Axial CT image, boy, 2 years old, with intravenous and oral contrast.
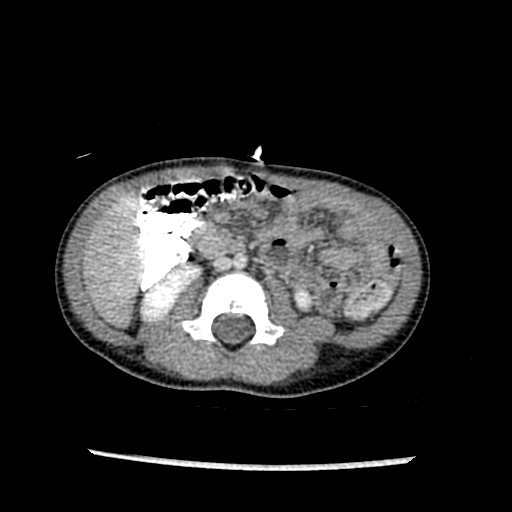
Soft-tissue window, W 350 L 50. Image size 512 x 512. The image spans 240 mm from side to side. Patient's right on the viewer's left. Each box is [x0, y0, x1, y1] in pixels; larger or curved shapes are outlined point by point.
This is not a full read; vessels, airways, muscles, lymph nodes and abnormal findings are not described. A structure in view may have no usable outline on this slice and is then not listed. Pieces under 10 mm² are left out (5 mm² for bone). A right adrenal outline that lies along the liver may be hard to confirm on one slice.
Structures:
Liver: outline 136,187 140,188 140,196 135,221 139,236 146,244 145,264 130,325 121,330 104,321 94,309 84,285 82,257 86,237 99,214 122,194
Right kidney: outline 183,263 200,265 202,267 202,274 180,294 167,316 158,321 149,323 144,322 140,318 139,313 144,292 171,268
Left kidney: [294, 285, 313, 312]
Bones: outline 236,273 244,275 260,286 267,308 267,319 273,325 283,329 281,335 273,343 253,344 251,342 256,333 256,325 247,313 228,311 216,315 210,326 214,338 212,341 194,339 184,329 182,325 184,321 195,320 202,314 203,300 213,283 219,278
Skin surface: outline 185,157 223,157 324,170 365,183 393,200 417,228 430,268 425,306 401,348 373,371 340,387 299,398 273,399 224,391 184,391 161,387 126,373 86,347 66,323 55,288 56,254 69,220 81,203 111,178 153,162